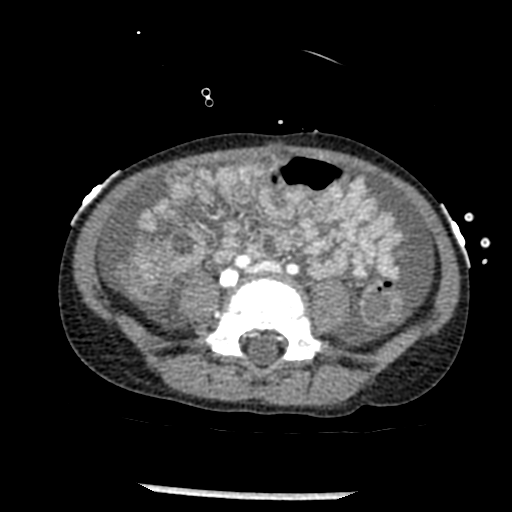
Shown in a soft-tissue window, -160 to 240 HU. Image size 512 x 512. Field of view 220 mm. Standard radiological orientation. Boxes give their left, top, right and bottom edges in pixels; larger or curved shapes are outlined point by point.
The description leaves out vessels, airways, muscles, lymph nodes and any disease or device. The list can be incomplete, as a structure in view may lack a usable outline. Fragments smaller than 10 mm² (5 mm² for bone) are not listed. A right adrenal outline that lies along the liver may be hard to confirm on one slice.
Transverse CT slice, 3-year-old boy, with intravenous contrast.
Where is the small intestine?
Outline (265, 153) (279, 158) (266, 176) (267, 184) (274, 190) (293, 188) (318, 197) (362, 174) (368, 194) (377, 201) (380, 210) (395, 216) (395, 225) (403, 234) (394, 248) (403, 250) (403, 255) (394, 262) (399, 268) (399, 277) (395, 280) (381, 275) (373, 265) (368, 265) (365, 268) (367, 278) (358, 279) (352, 274) (350, 264) (339, 276) (316, 280) (306, 270) (308, 255) (298, 247) (269, 258) (256, 259) (240, 252) (226, 264) (208, 257) (192, 269) (177, 273) (164, 245) (174, 226) (161, 219) (154, 230) (140, 228) (137, 223) (143, 210) (168, 194) (164, 181) (166, 173) (179, 166) (212, 171).
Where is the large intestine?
Outline (141, 230) (149, 230) (157, 236) (174, 270) (174, 277) (169, 288) (163, 295) (152, 300) (137, 297) (122, 288) (116, 281) (116, 272) (127, 259) (134, 236); outline (298, 156) (327, 160) (341, 167) (347, 173) (348, 178) (341, 184) (330, 187) (318, 195) (314, 195) (300, 187) (272, 187) (268, 183) (268, 175) (271, 170) (284, 160); outline (375, 276) (382, 276) (390, 280) (395, 285) (406, 304) (403, 315) (392, 325) (381, 329) (368, 326) (365, 323) (361, 312) (361, 301) (364, 290) (370, 279).
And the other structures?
- Bones: outline (260, 282) (286, 284) (299, 296) (303, 306) (302, 315) (309, 323) (310, 335) (320, 344) (312, 357) (301, 360) (285, 359) (288, 340) (274, 328) (252, 328) (244, 332) (238, 338) (241, 353) (239, 356) (224, 355) (212, 349) (212, 345) (206, 340) (228, 311) (232, 296) (241, 287)
- Skin surface: outline (297, 132) (334, 134) (380, 152) (415, 177) (462, 222) (470, 265) (467, 320) (458, 352) (438, 382) (405, 403) (370, 407) (326, 418) (200, 409) (130, 391) (88, 367) (66, 336) (58, 297) (62, 253) (72, 220) (87, 195) (117, 171) (191, 140) (228, 133)